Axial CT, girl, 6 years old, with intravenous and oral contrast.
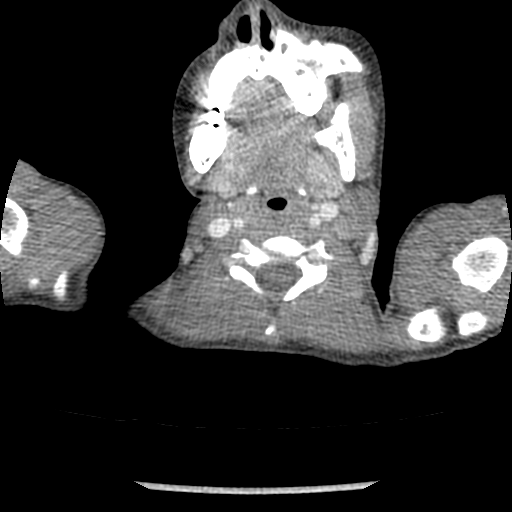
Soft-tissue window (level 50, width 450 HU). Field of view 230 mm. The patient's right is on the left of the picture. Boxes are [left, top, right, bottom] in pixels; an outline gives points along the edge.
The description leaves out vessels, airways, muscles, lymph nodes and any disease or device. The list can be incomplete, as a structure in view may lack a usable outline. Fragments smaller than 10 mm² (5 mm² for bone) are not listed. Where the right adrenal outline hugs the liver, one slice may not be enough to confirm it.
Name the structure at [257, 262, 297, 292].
Spinal canal.
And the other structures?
Bones: [1, 198, 28, 254]; [54, 273, 65, 295]; [189, 112, 226, 173]; outline 278,30 291,34 304,45 317,41 323,46 342,46 354,56 361,69 327,75 324,82 327,97 320,109 310,116 296,108 283,83 271,75 260,78 245,75 225,97 223,110 209,107 206,102 212,96 210,80 218,63 233,52 247,48 257,47 270,54 275,47 271,32 275,34; [229, 261, 258, 290]; [232, 240, 272, 267]; outline 276,236 287,236 290,238 294,236 293,238 296,241 306,245 311,241 314,243 322,240 325,252 332,256 331,259 321,259 321,263 325,264 327,268 325,278 319,283 308,287 290,300 284,299 284,296 303,275 301,268 296,264 296,261 300,256 287,256 279,251 274,251 263,246 263,242; outline 340,103 347,103 350,110 348,114 348,127 354,146 355,157 354,176 350,181 342,179 338,159 335,153 327,146 320,144 312,136 313,134 309,132 311,128 318,132 331,126 332,124 330,120 334,115 337,105; [408, 309, 443, 342]; [452, 237, 507, 292]; [458, 312, 486, 335]
Skin surface: outline 22,168 33,168 77,188 94,203 103,220 103,246 85,301 76,309 61,311 21,305 1,296 1,205 14,176; outline 240,0 275,1 283,11 300,20 347,28 363,37 375,53 385,102 379,210 382,270 386,267 388,254 407,225 431,206 494,197 510,209 511,279 507,300 510,304 499,327 489,338 474,346 423,361 396,366 349,365 295,354 181,347 155,337 134,320 131,308 135,300 174,267 191,212 191,198 178,168 173,143 172,114 176,92 186,69 211,43 236,1